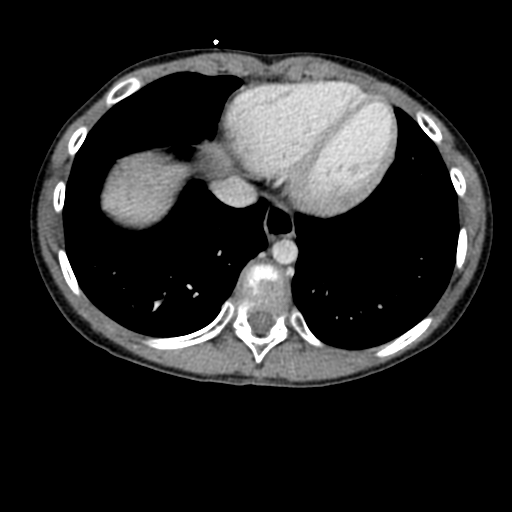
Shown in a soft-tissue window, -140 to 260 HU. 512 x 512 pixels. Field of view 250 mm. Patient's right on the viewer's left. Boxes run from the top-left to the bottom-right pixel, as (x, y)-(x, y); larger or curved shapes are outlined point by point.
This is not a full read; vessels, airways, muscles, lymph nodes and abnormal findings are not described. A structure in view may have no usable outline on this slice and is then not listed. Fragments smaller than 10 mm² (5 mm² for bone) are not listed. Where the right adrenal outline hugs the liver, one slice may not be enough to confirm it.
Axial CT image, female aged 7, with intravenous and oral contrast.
Structures:
| Label | Position |
|---|---|
| Right lung | outline (179, 71) (234, 75) (242, 83) (227, 100) (216, 134) (197, 143) (191, 156) (179, 158) (163, 149) (153, 148) (119, 158) (102, 185) (101, 210) (124, 228) (146, 229) (167, 215) (188, 181) (199, 178) (229, 206) (245, 207) (260, 198) (266, 199) (281, 211) (281, 231) (272, 235) (268, 246) (245, 265) (230, 296) (208, 324) (183, 335) (153, 337) (120, 325) (84, 294) (66, 254) (62, 209) (74, 156) (93, 125) (114, 104) (153, 80); area 76.9 cm² |
| Liver | outline (149, 149) (160, 151) (171, 161) (192, 160) (195, 171) (157, 223) (146, 228) (122, 226) (101, 208) (105, 182) (118, 161); area 12.3 cm² |
| Heart | outline (328, 80) (353, 84) (387, 102) (395, 120) (395, 145) (388, 167) (364, 197) (333, 213) (316, 214) (299, 210) (276, 189) (230, 131) (238, 100) (253, 88); area 39.8 cm² |
| Vertebral canal | (249, 309)-(273, 331) |
| Esophagus | (265, 206)-(293, 238); area 1.8 cm² |
| Left lung | outline (398, 108) (433, 142) (449, 174) (457, 197) (455, 262) (443, 293) (413, 326) (371, 347) (336, 347) (323, 342) (311, 331) (294, 302) (292, 279) (299, 251) (294, 217) (303, 214) (320, 219) (333, 218) (358, 206) (373, 192) (395, 158) (398, 142) (395, 110); area 57.9 cm² |
| Bone | (53, 182)-(64, 210); (59, 251)-(78, 293); (68, 127)-(86, 153); outline (130, 78) (137, 79) (140, 83) (139, 86) (128, 95) (117, 101) (108, 103) (107, 97) (114, 87) (119, 83) (124, 82); outline (227, 302) (229, 302) (233, 306) (233, 312) (222, 328) (209, 339) (189, 346) (175, 349) (160, 349) (149, 343) (153, 340) (185, 336) (204, 328) (217, 317); outline (244, 307) (246, 307) (246, 321) (250, 327) (251, 334) (254, 337) (266, 338) (279, 318) (283, 319) (286, 328) (286, 336) (272, 346) (258, 362) (256, 361) (251, 348) (237, 335) (236, 329) (234, 327) (234, 322) (238, 316) (238, 310); (250, 267)-(276, 282); (294, 315)-(318, 344); outline (427, 319) (430, 321) (429, 324) (425, 330) (413, 341) (401, 349) (388, 355) (381, 356) (378, 354) (385, 347) (393, 343) (420, 322); (418, 113)-(441, 141); (450, 168)-(465, 194); (457, 229)-(467, 266) |
| Body surface (skin) | outline (200, 48) (262, 53) (318, 52) (358, 60) (413, 88) (458, 130) (485, 175) (492, 204) (493, 231) (489, 257) (479, 285) (460, 318) (440, 339) (391, 367) (359, 379) (319, 387) (272, 387) (197, 381) (149, 369) (103, 350) (68, 322) (46, 288) (31, 245) (30, 205) (42, 162) (67, 120) (118, 73) (148, 58) |